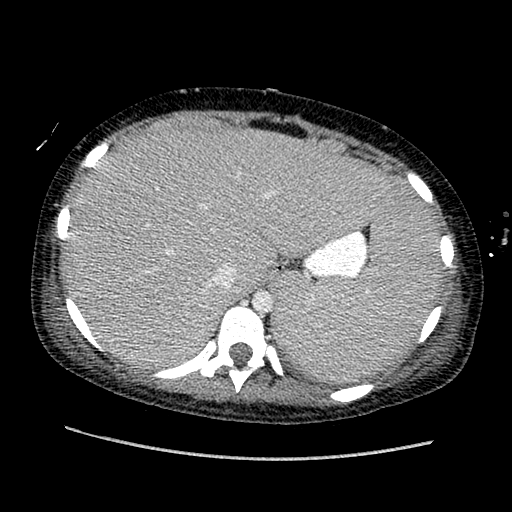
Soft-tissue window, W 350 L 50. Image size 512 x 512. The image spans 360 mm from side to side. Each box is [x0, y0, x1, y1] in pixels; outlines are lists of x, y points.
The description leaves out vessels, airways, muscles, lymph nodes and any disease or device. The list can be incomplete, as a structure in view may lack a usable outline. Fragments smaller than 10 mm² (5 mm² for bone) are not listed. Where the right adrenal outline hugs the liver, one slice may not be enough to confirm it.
Transverse CT slice, 12 y, female, with intravenous and oral contrast.
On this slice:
Spinal canal at [228, 342, 252, 364]. Esophagus at [270, 260, 284, 274]. Liver at outline 194,127 227,127 278,134 363,162 395,179 401,204 389,242 382,253 370,254 371,231 368,225 363,225 307,255 274,258 269,264 269,276 223,313 212,337 198,353 170,367 147,367 120,359 104,349 70,299 65,281 67,233 80,188 110,150 131,138. The spleen is at outline 404,182 408,182 422,200 434,224 439,245 437,288 417,335 395,360 367,377 350,382 326,382 304,376 290,362 270,330 269,321 276,301 268,290 268,284 285,271 295,271 311,278 349,279 357,276 369,258 380,256 387,250 404,205 400,191. The stomach is at [302, 231, 367, 277]. The skeleton is at [57, 207, 70, 238]; outline 67,299 71,301 80,313 92,337 99,347 95,346 90,342 76,326 67,309; outline 103,144 107,146 107,149 105,153 95,163 95,165 85,165 85,160 89,153 96,147; outline 236,307 242,307 259,318 263,329 263,339 268,346 274,349 281,366 281,374 273,368 265,353 262,356 263,365 253,369 236,391 229,371 250,369 248,362 253,353 251,345 238,341 233,343 228,350 233,363 230,366 222,364 214,370 211,376 203,375 199,369 176,378 163,378 156,375 158,372 174,368 194,358 211,341 215,344 215,349 208,360 214,358 219,351 218,336 224,316 229,310; outline 367,384 372,386 371,389 367,393 358,398 343,402 336,400 331,396 333,393 341,389; outline 409,174 418,177 425,184 431,193 431,201 426,201 412,186 408,179; outline 437,307 440,308 438,320 425,339 420,341 419,338 421,335 423,325 427,317; [440, 236, 453, 266]. Outer skin contour at outline 206,86 269,88 350,110 395,131 438,168 467,212 481,251 483,270 483,298 473,345 463,367 449,383 410,401 350,419 301,425 239,423 176,413 126,399 74,375 47,352 32,317 30,280 40,212 58,168 85,135 118,112 164,92.